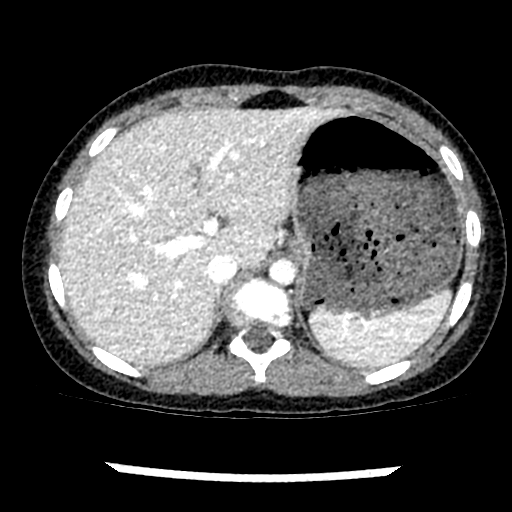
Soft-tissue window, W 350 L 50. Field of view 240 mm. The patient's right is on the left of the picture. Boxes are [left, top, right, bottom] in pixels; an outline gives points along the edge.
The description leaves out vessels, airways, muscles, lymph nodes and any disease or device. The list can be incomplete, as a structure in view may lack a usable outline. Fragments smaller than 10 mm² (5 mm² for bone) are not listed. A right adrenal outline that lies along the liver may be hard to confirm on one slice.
CT, axial slice, 7 y, girl, IV contrast given.
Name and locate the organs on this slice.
The liver is at outline 302,106 334,108 337,112 315,122 301,136 289,173 289,213 280,227 278,239 261,258 240,269 218,289 203,339 182,355 153,364 124,358 100,344 79,318 62,269 62,242 72,205 100,156 135,124 159,113. Right adrenal gland at [215, 292, 221, 316]. Spinal canal: [248, 329, 269, 349]. The stomach is at outline 348,112 376,118 427,150 451,178 462,210 464,245 454,277 411,308 377,318 307,310 300,304 303,257 291,203 294,162 303,138 312,127 326,118. Spleen: outline 448,290 451,291 449,304 432,334 413,352 390,363 362,365 341,360 322,347 310,328 309,316 315,311 358,320 385,319 405,314. Bones: [48, 265, 64, 303]; [56, 189, 71, 218]; [90, 129, 114, 155]; outline 96,348 101,348 117,356 134,368 137,374 129,375 107,366 96,356 94,352; outline 238,336 241,338 246,347 256,354 263,354 268,351 279,338 287,341 289,344 289,348 285,353 275,358 268,364 265,369 264,379 262,381 258,381 255,378 255,372 251,365 245,359 233,353 230,349 232,341; [234, 282, 288, 325]; outline 397,362 408,363 407,368 401,374 392,379 380,383 371,383 367,380 367,377 370,374; [441, 147, 461, 177]; outline 465,284 469,285 471,289 469,300 461,315 454,323 451,323 450,314 452,307 458,292 461,287; [466, 212, 479, 244]. The skin surface is at outline 196,64 232,64 276,70 339,66 371,72 421,96 458,130 483,166 497,197 510,245 510,274 484,344 457,377 435,391 406,401 355,411 283,417 249,412 175,411 127,403 85,388 53,361 33,325 22,284 24,233 38,189 64,147 100,109 160,74.